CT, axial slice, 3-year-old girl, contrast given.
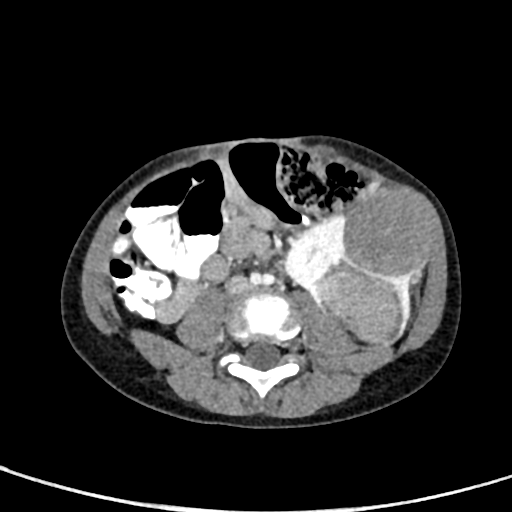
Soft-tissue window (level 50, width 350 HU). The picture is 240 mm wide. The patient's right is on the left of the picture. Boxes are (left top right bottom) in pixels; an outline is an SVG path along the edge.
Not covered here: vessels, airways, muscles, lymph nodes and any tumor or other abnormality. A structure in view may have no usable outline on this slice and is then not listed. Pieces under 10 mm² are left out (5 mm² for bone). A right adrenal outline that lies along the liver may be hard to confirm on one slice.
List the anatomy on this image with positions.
| Structure | Location |
|---|---|
| Large intestine | outline M122 218L128 220L133 226L131 238L143 266L163 272L173 285L172 294L155 303V319H147L128 310L112 289L108 263L116 231Z; outline M250 141L282 142L307 148L370 170L374 176L365 188L364 197L350 210L304 227L285 226L271 211L247 197L230 169V149Z; 26.4 cm² |
| Small intestine | outline M221 152L226 155L227 168L239 190L251 203L275 217L276 224L269 235V250L264 255L247 258L228 255L229 275L218 283L204 279L199 297L191 308L173 323H160L156 306L174 295L176 277L157 269L141 251L133 237L135 225L124 215V210L139 189L153 178Z; 30.6 cm² |
| Left kidney | outline M393 189L407 192L426 208L431 228L430 253L428 260L409 277L410 313L403 333L390 345H369L352 338L323 313L307 290L288 275L286 258L290 248L313 225L348 213L373 194Z; 33.3 cm² |
| Bones | outline M231 354L236 355L239 358L238 362L243 366H247L263 372L289 363L296 364L298 369L294 374L284 377L275 383L263 396H261L248 381L241 377L233 375L228 370V362L225 364L221 363V360L224 357Z; (244 296 299 339) |
| Skin surface | outline M310 134L343 138L378 152L420 180L441 203L457 246L461 311L455 339L439 370L414 393L378 411L335 423L291 429H248L196 423L155 411L111 387L72 347L60 309L66 264L94 211L131 174L168 152L247 138L275 139Z |